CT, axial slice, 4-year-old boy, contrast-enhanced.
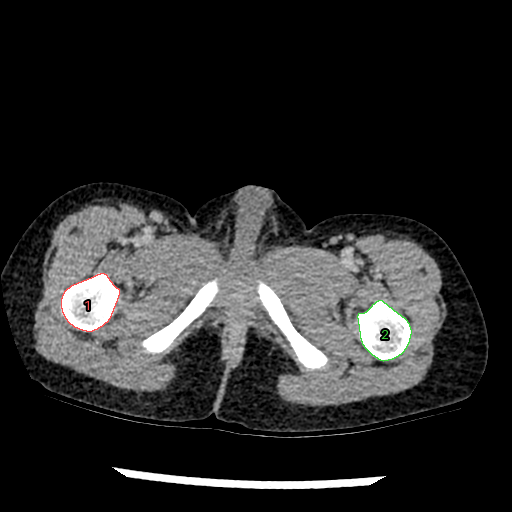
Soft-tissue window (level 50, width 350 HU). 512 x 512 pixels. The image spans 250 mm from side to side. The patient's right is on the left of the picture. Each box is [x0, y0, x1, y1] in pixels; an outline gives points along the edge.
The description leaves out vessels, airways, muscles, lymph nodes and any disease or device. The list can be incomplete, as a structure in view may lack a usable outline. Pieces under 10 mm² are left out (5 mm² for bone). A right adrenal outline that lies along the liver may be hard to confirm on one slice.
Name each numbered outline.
1: upper right femur
2: upper left femur
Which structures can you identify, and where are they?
The upper right femur is at [61, 273, 119, 331]. Upper left femur at [357, 300, 411, 361]. The remaining bones are at outline 213,281 216,283 217,291 204,310 193,319 165,349 159,352 149,351 143,345 143,342 156,332 169,325 189,305 196,294 206,284; outline 261,283 271,289 278,297 294,329 325,356 327,360 322,366 314,368 307,367 298,359 298,356 290,341 272,319 260,299 258,290. Body surface (skin): outline 93,183 134,186 189,206 239,188 257,186 275,193 309,221 344,214 387,214 419,222 446,243 475,294 487,333 483,370 470,392 450,405 366,426 301,433 259,431 216,420 169,422 144,419 58,395 33,377 22,358 1,300 1,266 29,225 48,205 70,190.